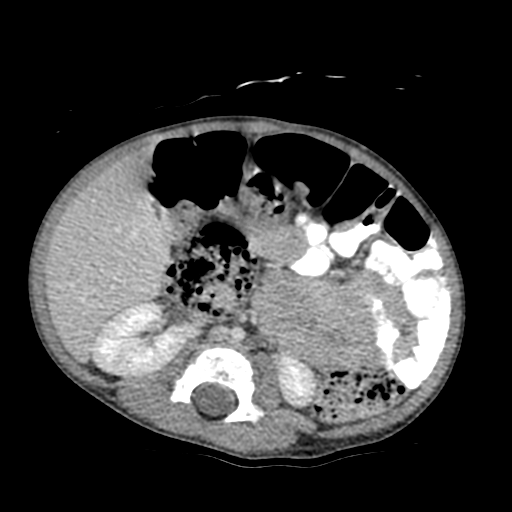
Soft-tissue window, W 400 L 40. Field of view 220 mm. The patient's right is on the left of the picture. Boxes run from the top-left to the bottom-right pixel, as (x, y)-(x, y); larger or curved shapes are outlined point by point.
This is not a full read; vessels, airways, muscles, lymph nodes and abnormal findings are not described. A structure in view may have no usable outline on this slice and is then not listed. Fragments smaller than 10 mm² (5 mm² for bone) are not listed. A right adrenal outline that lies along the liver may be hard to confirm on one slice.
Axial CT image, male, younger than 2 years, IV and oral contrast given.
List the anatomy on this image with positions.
[{"structure": "liver", "location": ["outline (147, 145) (151, 146) (151, 152) (140, 189) (168, 239) (168, 254) (157, 294) (152, 299) (131, 303) (105, 319) (91, 340) (87, 362) (80, 363) (61, 340) (49, 312) (45, 290) (48, 251) (58, 223) (74, 199) (111, 166)"], "area": "29.4 cm²"},
{"structure": "small intestine", "location": ["outline (391, 183) (428, 221) (439, 248) (449, 294) (449, 326) (443, 349) (432, 370) (413, 391) (392, 372) (368, 364) (356, 363) (344, 369) (317, 373) (305, 361) (278, 349) (262, 335) (257, 327) (256, 310) (251, 306) (262, 280) (262, 263) (255, 245) (238, 224) (244, 216) (272, 223) (299, 212) (312, 211) (335, 229) (339, 224) (363, 215)"], "area": "53.6 cm²"},
{"structure": "large intestine", "location": ["outline (216, 129) (252, 134) (280, 131) (308, 134) (339, 148) (389, 182) (361, 215) (340, 222) (334, 228) (320, 213) (310, 209) (271, 222) (246, 215) (240, 217) (236, 224) (257, 253) (260, 279) (248, 304) (236, 318) (228, 321) (176, 309) (164, 299) (161, 284) (170, 254) (170, 239) (141, 186) (157, 141)", "outline (355, 365) (370, 366) (391, 373) (407, 388) (406, 398) (383, 413) (359, 421) (338, 425) (319, 421) (311, 411) (318, 377)"], "area": "57.0 cm²"},
{"structure": "right kidney", "location": ["outline (142, 303) (154, 303) (162, 309) (161, 317) (137, 334) (135, 342) (145, 348) (170, 326) (188, 322) (193, 317) (206, 318) (212, 324) (203, 327) (197, 336) (188, 339) (177, 355) (159, 371) (135, 376) (118, 376) (104, 371) (92, 359) (92, 346) (98, 332) (121, 311)"], "area": "9.2 cm²"},
{"structure": "left kidney", "location": ["(271, 353)-(314, 408)"], "area": "3.0 cm²"},
{"structure": "bones", "location": ["outline (218, 347) (232, 349) (249, 362) (252, 371) (250, 380) (254, 388) (250, 400) (255, 408) (262, 413) (254, 421) (227, 422) (225, 420) (237, 409) (239, 399) (232, 388) (217, 381) (199, 383) (192, 389) (188, 402) (171, 399) (176, 382) (183, 376) (187, 368) (194, 364) (205, 350)"]},
{"structure": "skin surface", "location": ["outline (248, 116) (320, 128) (364, 146) (401, 175) (434, 216) (449, 242) (463, 288) (464, 317) (459, 348) (444, 383) (433, 399) (411, 421) (382, 439) (317, 457) (239, 457) (159, 433) (133, 421) (72, 380) (42, 342) (32, 311) (33, 262) (44, 218) (63, 188) (94, 159) (141, 134) (204, 118)"]}]